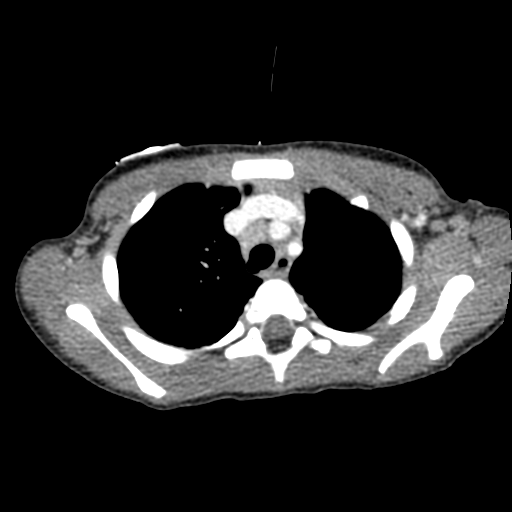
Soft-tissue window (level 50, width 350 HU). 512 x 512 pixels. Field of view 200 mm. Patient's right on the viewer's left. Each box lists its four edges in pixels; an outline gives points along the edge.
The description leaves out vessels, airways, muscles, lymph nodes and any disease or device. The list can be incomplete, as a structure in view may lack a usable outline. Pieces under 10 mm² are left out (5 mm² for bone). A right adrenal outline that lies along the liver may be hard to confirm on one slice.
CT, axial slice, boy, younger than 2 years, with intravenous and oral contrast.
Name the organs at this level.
Right lung, thymus, vertebral canal, esophagus and left lung.
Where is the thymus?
Outline (255, 180) (269, 181) (299, 188) (303, 196) (304, 208) (301, 209) (292, 199) (284, 195) (267, 192) (255, 195) (253, 193).
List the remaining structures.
Right lung: outline (188, 184) (197, 184) (206, 190) (234, 188) (237, 191) (239, 200) (222, 213) (221, 225) (237, 243) (244, 266) (254, 248) (262, 244) (267, 247) (267, 265) (255, 271) (245, 269) (258, 283) (233, 326) (215, 341) (203, 343) (199, 340) (192, 346) (159, 339) (138, 322) (122, 297) (118, 271) (120, 248) (130, 231) (161, 198)
Vertebral canal: left=262, top=315, right=291, bottom=349
Esophagus: left=271, top=251, right=291, bottom=277
Left lung: outline (317, 189) (329, 190) (350, 205) (377, 217) (388, 229) (399, 255) (401, 269) (397, 296) (384, 313) (361, 329) (346, 331) (328, 325) (290, 280) (292, 266) (304, 250) (306, 196)
Bone: outline (76, 303) (82, 304) (89, 310) (96, 325) (104, 337) (147, 378) (162, 388) (165, 391) (164, 394) (156, 397) (142, 391) (137, 384) (133, 374) (125, 364) (116, 357) (88, 329) (68, 316) (66, 313) (66, 309) (71, 304); left=102, top=255, right=117, bottom=301; outline (125, 327) (131, 328) (161, 344) (187, 352) (185, 354) (185, 359) (181, 362) (172, 364) (163, 363) (152, 359) (142, 353) (130, 341) (124, 330); left=130, top=192, right=155, bottom=222; outline (238, 322) (240, 322) (243, 325) (243, 332) (239, 336) (224, 345) (218, 347) (210, 347) (229, 333); outline (253, 327) (259, 330) (260, 337) (265, 345) (265, 350) (269, 355) (277, 355) (289, 350) (292, 347) (294, 334) (299, 327) (305, 328) (314, 340) (328, 340) (330, 347) (326, 353) (322, 353) (311, 345) (310, 340) (308, 341) (287, 363) (283, 371) (283, 378) (279, 381) (276, 379) (272, 364) (263, 356) (253, 354) (229, 358) (225, 354) (229, 347) (242, 340); left=232, top=159, right=293, bottom=179; left=246, top=279, right=305, bottom=322; left=312, top=323, right=372, bottom=346; left=354, top=198, right=366, bottom=206; outline (461, 274) (469, 276) (474, 286) (460, 300) (452, 318) (440, 336) (439, 344) (442, 354) (436, 359) (431, 359) (426, 344) (422, 341) (416, 342) (398, 355) (382, 373) (379, 367) (386, 355) (431, 317) (444, 286) (451, 278); left=389, top=286, right=415, bottom=323; left=391, top=221, right=413, bottom=264
Body surface (skin): outline (298, 140) (352, 142) (397, 152) (422, 165) (453, 194) (510, 214) (511, 282) (506, 304) (510, 304) (510, 308) (484, 341) (441, 371) (400, 385) (162, 409) (126, 399) (87, 381) (58, 360) (30, 329) (16, 296) (16, 278) (23, 258) (39, 242) (67, 231) (76, 223) (97, 182) (120, 160) (140, 150) (166, 144)